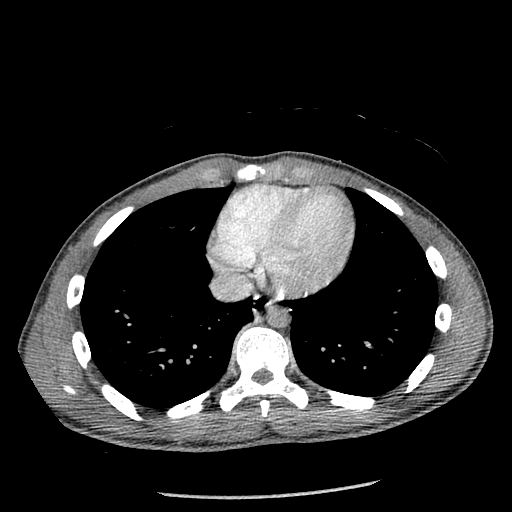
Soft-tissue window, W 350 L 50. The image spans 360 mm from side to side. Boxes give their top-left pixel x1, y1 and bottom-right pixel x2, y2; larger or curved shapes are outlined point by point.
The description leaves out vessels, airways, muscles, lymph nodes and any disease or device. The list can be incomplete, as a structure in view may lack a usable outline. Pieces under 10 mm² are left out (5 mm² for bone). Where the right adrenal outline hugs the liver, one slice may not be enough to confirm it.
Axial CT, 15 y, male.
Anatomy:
| Structure | Location |
|---|---|
| Right lung | outline [207, 188, 229, 190, 205, 240, 203, 255, 211, 271, 207, 283, 209, 293, 222, 304, 249, 299, 252, 319, 237, 330, 227, 365, 211, 386, 184, 401, 151, 407, 120, 392, 96, 364, 82, 322, 84, 286, 100, 249, 131, 214, 163, 198] with a hole [121, 311, 127, 313, 130, 319, 126, 320, 120, 313] with a hole [160, 346, 166, 347, 167, 350, 153, 354, 146, 353, 150, 349] with a hole [190, 353, 194, 357, 188, 366, 185, 359] with a hole [162, 360, 166, 364, 164, 370, 157, 365] |
| Heart | outline [253, 183, 328, 184, 346, 194, 354, 213, 352, 245, 344, 267, 327, 285, 303, 297, 280, 298, 265, 291, 246, 293, 237, 290, 214, 271, 206, 255, 210, 232, 231, 194, 237, 188] |
| Esophagus | x1=251 y1=294 x2=271 y2=312 |
| Vertebral canal | x1=252 y1=370 x2=272 y2=383 |
| Left lung | outline [349, 188, 372, 198, 407, 229, 423, 252, 437, 288, 433, 332, 423, 356, 404, 379, 376, 395, 346, 393, 322, 385, 300, 368, 292, 348, 293, 310, 288, 302, 313, 296, 329, 286, 344, 271, 352, 254, 356, 212, 346, 191] with a hole [363, 339, 370, 341, 374, 348, 365, 348] |
| Bone | x1=66 y1=276 x2=83 y2=306; x1=72 y1=332 x2=89 y2=365; outline [124, 208, 130, 209, 127, 216, 104, 239, 97, 244, 94, 243, 96, 235, 102, 226, 113, 215]; outline [105, 386, 110, 386, 128, 399, 133, 405, 135, 412, 139, 418, 134, 419, 126, 415, 110, 403, 106, 399, 102, 391, 102, 389]; outline [201, 394, 205, 394, 205, 397, 200, 402, 200, 409, 198, 412, 182, 417, 171, 417, 169, 415, 169, 411, 173, 407]; outline [250, 328, 267, 328, 283, 339, 288, 351, 288, 361, 283, 368, 283, 373, 290, 382, 305, 392, 307, 403, 304, 407, 297, 406, 283, 395, 273, 393, 247, 395, 226, 411, 221, 407, 222, 393, 232, 387, 240, 377, 241, 368, 235, 350, 242, 334] with a hole [263, 366, 266, 366, 273, 374, 273, 378, 262, 385, 253, 381, 251, 376]; outline [249, 165, 260, 167, 264, 171, 262, 173, 257, 171, 253, 178, 251, 179, 241, 177, 238, 174, 239, 171]; x1=260 y1=400 x2=269 y2=415; x1=331 y1=392 x2=372 y2=410; outline [368, 190, 374, 190, 388, 197, 399, 206, 401, 212, 396, 213, 392, 211, 372, 197, 368, 193]; outline [429, 355, 433, 357, 433, 363, 430, 369, 422, 380, 409, 391, 408, 380, 410, 375, 422, 360]; x1=426 y1=248 x2=446 y2=277; x1=435 y1=304 x2=451 y2=331 |
| Body surface (skin) | outline [286, 151, 332, 158, 390, 184, 424, 206, 457, 237, 481, 275, 493, 319, 491, 348, 475, 379, 454, 398, 417, 419, 372, 435, 337, 441, 274, 443, 209, 453, 187, 453, 120, 447, 66, 426, 36, 387, 22, 359, 19, 342, 38, 289, 68, 237, 103, 202, 175, 164, 207, 154, 261, 156] |